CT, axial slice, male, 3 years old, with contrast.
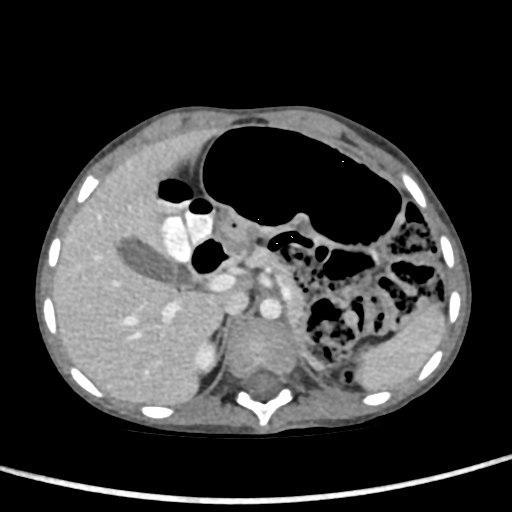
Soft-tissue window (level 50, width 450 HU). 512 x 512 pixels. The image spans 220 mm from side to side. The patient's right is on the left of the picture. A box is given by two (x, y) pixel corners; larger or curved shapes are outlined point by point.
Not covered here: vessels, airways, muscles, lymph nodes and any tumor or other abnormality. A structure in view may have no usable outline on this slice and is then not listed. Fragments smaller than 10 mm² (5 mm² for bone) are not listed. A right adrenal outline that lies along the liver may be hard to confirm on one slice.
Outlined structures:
- Liver: outline (214, 128) (217, 131) (202, 144) (190, 171) (189, 163) (185, 161) (177, 166) (174, 174) (160, 176) (155, 181) (155, 201) (167, 210) (157, 224) (165, 252) (132, 232) (118, 236) (113, 242) (113, 250) (118, 261) (130, 273) (149, 282) (193, 292) (224, 294) (227, 300) (221, 322) (199, 343) (193, 355) (198, 386) (191, 398) (167, 404) (120, 399) (102, 390) (81, 371) (62, 338) (54, 288) (64, 237) (76, 213) (104, 179) (124, 162) (167, 138)
- Gallbladder: outline (126, 234) (132, 234) (140, 238) (170, 261) (186, 265) (193, 275) (192, 284) (174, 285) (161, 283) (143, 277) (129, 269) (120, 260) (116, 252) (116, 242)
- Large bowel: outline (173, 176) (186, 180) (194, 193) (197, 196) (201, 195) (215, 209) (210, 233) (193, 244) (185, 261) (170, 257) (159, 230) (160, 224) (170, 210) (158, 203) (156, 185) (161, 178); outline (408, 197) (422, 209) (433, 229) (446, 284) (445, 303) (423, 307) (398, 330) (360, 338) (352, 346) (356, 384) (351, 387) (340, 382) (340, 369) (324, 366) (306, 344) (301, 326) (304, 296) (287, 267) (265, 248) (264, 237) (271, 232) (298, 226) (324, 243) (345, 249) (370, 250) (383, 243) (394, 231)
- Duodenum: outline (222, 212) (230, 213) (253, 229) (251, 244) (247, 252) (236, 262) (225, 266) (209, 277) (200, 278) (189, 263) (190, 254) (198, 242) (216, 232) (219, 216)
- Right kidney: (195, 341)-(216, 374)
- Stomach: outline (243, 124) (269, 124) (307, 132) (381, 171) (403, 195) (401, 213) (394, 228) (372, 247) (346, 247) (330, 243) (299, 224) (269, 231) (259, 229) (209, 200) (199, 182) (199, 167) (204, 153) (221, 131)
- Right adrenal: (216, 315)-(230, 357)
- Pancreas: outline (254, 247) (261, 248) (272, 255) (291, 276) (301, 295) (302, 300) (299, 317) (299, 328) (303, 345) (322, 366) (322, 369) (317, 370) (314, 368) (302, 354) (292, 315) (292, 293) (282, 277) (273, 267) (248, 267) (244, 263) (245, 257)
- Vertebral canal: (250, 371)-(277, 399)
- Spleen: outline (434, 305) (443, 313) (444, 329) (436, 348) (421, 367) (406, 379) (390, 387) (379, 390) (366, 390) (361, 387) (356, 377) (359, 352) (364, 348) (378, 346) (388, 341) (416, 315)
- Bone: (44, 299)-(55, 332); (49, 239)-(60, 266); (71, 368)-(101, 396); (78, 176)-(98, 202); (142, 406)-(172, 418); outline (284, 389) (289, 391) (291, 396) (290, 400) (277, 407) (264, 425) (260, 423) (260, 419) (253, 410) (243, 406) (237, 400) (238, 395) (241, 392) (244, 392) (249, 396) (251, 400) (262, 404) (266, 404) (269, 401) (276, 398); (364, 392)-(389, 405); (403, 175)-(425, 206); (419, 351)-(441, 379); (440, 237)-(453, 266); (449, 292)-(460, 321)
- Body surface (skin): outline (190, 106) (240, 110) (305, 106) (328, 110) (382, 136) (414, 164) (457, 233) (467, 261) (471, 288) (470, 312) (463, 340) (452, 363) (434, 385) (399, 409) (363, 423) (295, 430) (255, 439) (187, 437) (157, 431) (111, 416) (72, 389) (46, 349) (36, 314) (36, 272) (50, 222) (78, 174) (109, 142) (154, 115)